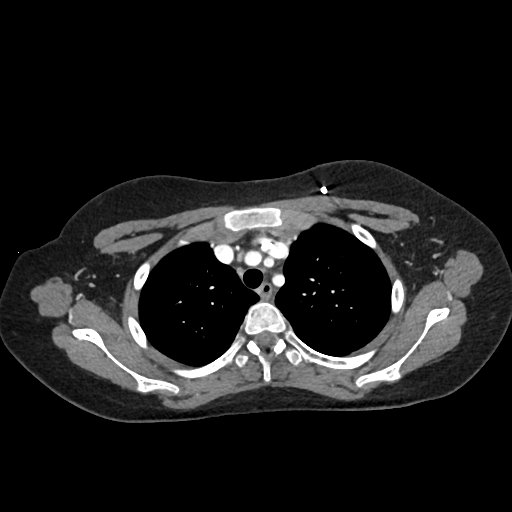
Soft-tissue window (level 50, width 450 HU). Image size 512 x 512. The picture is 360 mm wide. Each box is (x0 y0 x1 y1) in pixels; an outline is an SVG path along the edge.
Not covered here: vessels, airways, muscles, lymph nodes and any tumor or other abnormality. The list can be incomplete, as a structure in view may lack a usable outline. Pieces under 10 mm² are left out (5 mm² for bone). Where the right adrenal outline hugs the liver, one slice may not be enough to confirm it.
Pediatric CT, axial slice, male, 13 years old, with contrast.
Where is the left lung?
Outline M317 224L338 228L371 249L389 279V314L385 323L364 345L344 355H329L305 343L276 304V295L286 282L284 264L292 245L303 232Z.
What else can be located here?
- Spinal canal: outline M264 330L271 331L275 336L274 343L269 347H261L257 342V336L260 332Z
- Right lung: outline M193 241H206L219 261L243 272V283L259 296L248 309L230 346L201 366L180 364L155 349L149 343L137 313L139 293L153 266L170 250Z
- Esophagus: (258 282 272 297)
- Skeleton: outline M83 328H90L96 331L108 352L126 368L146 378L160 380L172 384L178 388L177 392L165 388H155L147 391H141L138 389L137 380L129 372L119 366L98 345L88 340L79 339L73 334L74 330Z; outline M131 317L137 322L145 336L144 347H142L134 339L130 331L128 319Z; outline M144 264H147L149 266V270L143 284L137 289L134 286V277L137 271Z; outline M235 343H237L239 347L231 360L211 373L198 377H186L179 374L176 371L194 370L206 366L219 358Z; outline M254 208H277L280 212L279 217L281 223L279 225L242 227L237 230H233L226 226L224 220L226 214L233 211L249 210Z; (236 355 247 366); outline M260 303L270 304L278 311L285 326L284 329L281 331H270L268 329H264L257 333H248L246 331L247 316L251 308Z; outline M250 341H252L259 348V355L263 358L269 367L268 380L264 378V365L260 358L256 354L251 352L247 346Z; (274 339 285 353); outline M290 331L308 347L326 356L336 358H350L366 354L368 352L373 353L366 361L360 365L346 369L332 368L316 363L314 361H305L303 359L295 363L290 361L286 355V353L289 351L290 352L293 350H297V348L292 343H290L286 337L287 333Z; outline M354 225L359 226L369 233L375 242V245L373 247L365 243L355 235L352 230V226Z; outline M439 308H447L449 310L448 314L443 319L435 322L429 327L419 343L401 363L398 369L399 377L396 379H380L369 381L359 386L356 383V381L361 376L382 370L401 359L420 338L424 331L428 314L432 310Z; outline M397 280L401 283L403 289V300L400 308L397 311H394L392 308V289L394 283Z
- Outer skin contour: outline M342 160L378 162L423 182L479 219L495 236L510 262V327L482 367L451 393L389 409L262 411L186 421L130 423L100 417L65 400L38 380L1 343V288L18 258L53 239L82 206L105 190L135 178L158 175L210 181L278 178Z